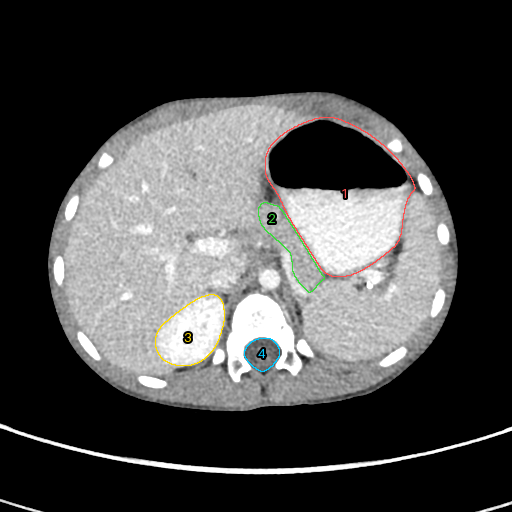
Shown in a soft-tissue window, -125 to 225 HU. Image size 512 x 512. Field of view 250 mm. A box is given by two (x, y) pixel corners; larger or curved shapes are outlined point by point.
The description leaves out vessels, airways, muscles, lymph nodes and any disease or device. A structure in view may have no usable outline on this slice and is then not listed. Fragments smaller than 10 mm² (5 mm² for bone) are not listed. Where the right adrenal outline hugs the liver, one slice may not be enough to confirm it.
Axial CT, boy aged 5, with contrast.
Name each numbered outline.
1: stomach
2: pancreas
3: right kidney
4: spinal canal
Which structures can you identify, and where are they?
Liver: outline (241, 105) (276, 106) (312, 115) (284, 130) (265, 150) (260, 173) (262, 200) (256, 207) (256, 217) (270, 244) (232, 287) (222, 293) (209, 292) (192, 299) (159, 325) (153, 346) (158, 357) (174, 367) (172, 370) (160, 374) (127, 371) (109, 361) (96, 348) (76, 324) (70, 311) (65, 284) (65, 252) (84, 192) (95, 175) (141, 136) (181, 120)
Right kidney: outline (208, 294) (217, 295) (224, 309) (223, 326) (213, 350) (204, 359) (191, 365) (175, 365) (163, 360) (155, 347) (155, 336) (160, 326) (187, 304)
Spinal canal: (244, 338)-(279, 371)
Pancreas: outline (263, 202) (279, 206) (324, 276) (324, 279) (312, 291) (308, 292) (294, 276) (290, 253) (261, 225) (258, 216) (258, 207)
Stomach: outline (319, 117) (341, 119) (370, 134) (398, 159) (415, 187) (407, 199) (401, 234) (395, 246) (369, 266) (346, 276) (331, 276) (320, 268) (265, 174) (265, 156) (270, 145) (287, 130)
Spleen: outline (414, 192) (422, 194) (437, 212) (436, 233) (442, 259) (439, 283) (425, 323) (409, 341) (371, 361) (346, 362) (321, 354) (306, 337) (303, 308) (316, 288) (329, 278) (348, 280) (358, 290) (384, 290) (391, 294) (396, 291) (394, 273) (402, 249) (404, 216)
Bones: (54, 256)-(64, 284); (65, 196)-(78, 220); (78, 332)-(99, 359); (99, 153)-(112, 167); (138, 375)-(166, 388); (213, 349)-(224, 363); outline (256, 293) (267, 296) (279, 306) (285, 322) (291, 328) (293, 349) (301, 366) (294, 375) (284, 367) (278, 369) (275, 365) (282, 354) (280, 346) (271, 338) (259, 336) (250, 340) (243, 347) (243, 357) (250, 369) (239, 375) (239, 381) (234, 381) (229, 372) (226, 343) (232, 331) (232, 321) (237, 305) (249, 295); (296, 339)-(312, 356); (380, 347)-(406, 366); (388, 139)-(401, 151); (418, 174)-(432, 194); (431, 289)-(444, 316); (437, 224)-(448, 244)
Skin surface: outline (284, 92) (331, 92) (372, 108) (405, 135) (437, 179) (451, 212) (457, 238) (457, 281) (451, 306) (439, 332) (415, 361) (382, 387) (331, 403) (269, 406) (253, 411) (215, 411) (124, 394) (82, 360) (70, 344) (54, 307) (48, 281) (48, 248) (65, 194) (94, 153) (119, 128) (151, 108) (182, 98) (253, 97)